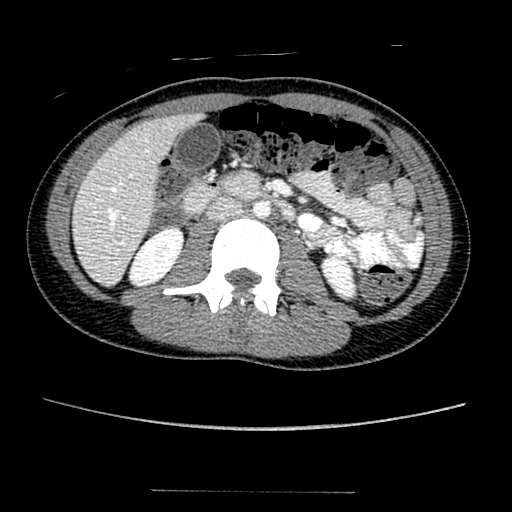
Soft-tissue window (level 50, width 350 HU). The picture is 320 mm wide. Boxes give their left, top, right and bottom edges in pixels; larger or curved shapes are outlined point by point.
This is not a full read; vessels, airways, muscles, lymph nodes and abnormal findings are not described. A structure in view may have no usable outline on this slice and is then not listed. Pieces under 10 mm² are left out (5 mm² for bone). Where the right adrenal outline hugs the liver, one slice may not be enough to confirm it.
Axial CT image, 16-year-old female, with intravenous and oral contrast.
Structures:
| Organ or tissue | Where |
|---|---|
| Liver | outline (188, 113) (206, 115) (183, 127) (159, 161) (150, 220) (121, 278) (111, 286) (99, 283) (81, 264) (72, 238) (72, 213) (82, 181) (96, 160) (130, 129) (156, 118); about 41.8 cm² on this slice |
| Right kidney | outline (168, 228) (177, 228) (182, 232) (181, 250) (174, 264) (163, 276) (151, 283) (146, 285) (133, 284) (130, 279) (130, 268) (138, 250) (154, 234); about 8.0 cm² on this slice |
| Large intestine | outline (172, 148) (175, 164) (180, 169) (196, 171) (197, 179) (186, 188) (181, 197) (180, 208) (186, 217) (185, 223) (183, 225) (164, 227) (151, 234) (148, 233) (148, 228) (153, 214) (158, 168); outline (249, 101) (290, 106) (362, 124) (392, 150) (399, 162) (399, 172) (393, 179) (378, 181) (363, 194) (351, 196) (339, 190) (332, 181) (333, 159) (327, 154) (314, 157) (289, 175) (263, 171) (241, 149) (223, 142) (214, 123) (220, 110); outline (375, 265) (390, 266) (410, 272) (413, 275) (409, 284) (397, 297) (389, 303) (380, 306) (366, 303) (362, 299) (360, 292) (360, 283) (364, 272); about 54.7 cm² on this slice |
| Gallbladder | outline (196, 124) (207, 124) (216, 130) (220, 140) (219, 151) (215, 158) (207, 165) (198, 169) (184, 169) (181, 168) (175, 160) (174, 154) (176, 143) (181, 134) (187, 128); about 6.6 cm² on this slice |
| Duodenum | outline (234, 170) (249, 170) (257, 173) (261, 189) (271, 196) (288, 202) (295, 210) (295, 219) (292, 222) (287, 222) (276, 207) (264, 197) (242, 201) (224, 192) (218, 193) (197, 216) (189, 217) (185, 214) (182, 200) (184, 194) (192, 185) (201, 180) (215, 180); about 9.8 cm² on this slice |
| Small intestine | outline (322, 156) (331, 160) (329, 178) (345, 196) (363, 196) (373, 186) (390, 184) (398, 177) (410, 182) (415, 193) (414, 208) (421, 215) (424, 235) (417, 267) (377, 262) (357, 269) (343, 255) (325, 252) (302, 233) (296, 223) (300, 212) (318, 215) (347, 235) (361, 231) (353, 221) (289, 180) (290, 176); about 34.2 cm² on this slice |
| Left kidney | outline (330, 255) (336, 255) (344, 258) (349, 263) (352, 269) (355, 279) (356, 293) (353, 299) (350, 301) (339, 297) (334, 292) (324, 276) (322, 271) (322, 262) (326, 257); about 4.4 cm² on this slice |
| Skeleton | outline (241, 218) (262, 224) (277, 245) (279, 257) (274, 281) (280, 291) (272, 316) (256, 307) (252, 289) (261, 281) (261, 276) (247, 267) (234, 268) (224, 274) (226, 281) (233, 287) (230, 292) (232, 296) (226, 306) (219, 306) (215, 312) (210, 309) (201, 292) (163, 292) (166, 288) (186, 287) (203, 281) (211, 269) (211, 251) (218, 232) (227, 223) |
| Outer skin contour | outline (204, 76) (298, 76) (334, 82) (385, 104) (423, 135) (457, 187) (470, 234) (469, 264) (461, 291) (451, 310) (429, 334) (408, 349) (374, 363) (322, 371) (294, 371) (236, 359) (174, 359) (122, 349) (81, 332) (50, 306) (34, 280) (26, 249) (28, 212) (36, 188) (50, 164) (82, 129) (104, 113) (160, 86) |